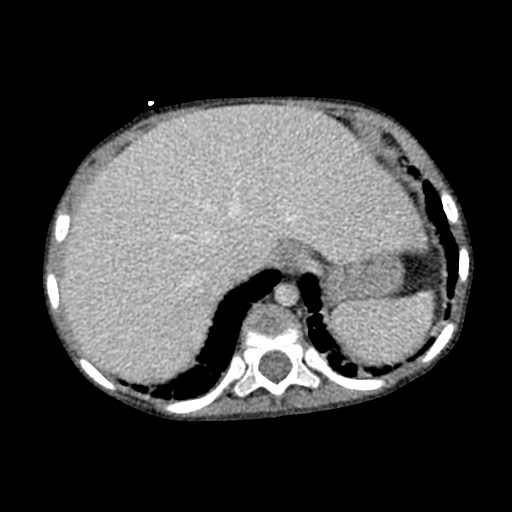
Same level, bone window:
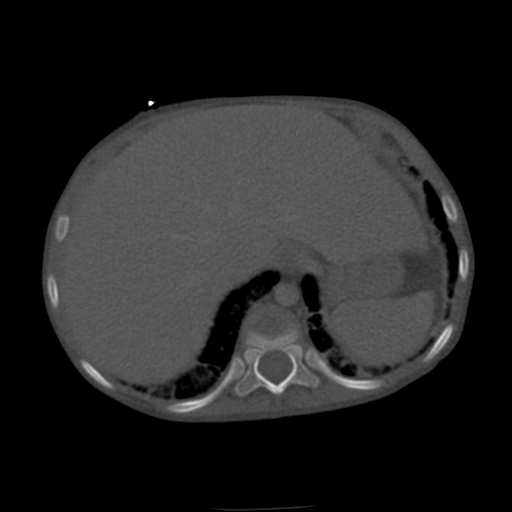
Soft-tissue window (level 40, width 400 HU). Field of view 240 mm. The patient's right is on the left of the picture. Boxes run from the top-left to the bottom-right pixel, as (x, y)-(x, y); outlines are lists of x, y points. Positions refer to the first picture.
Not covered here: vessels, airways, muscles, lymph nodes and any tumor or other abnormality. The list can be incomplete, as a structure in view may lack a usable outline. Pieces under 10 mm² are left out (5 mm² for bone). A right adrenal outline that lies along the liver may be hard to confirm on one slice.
Axial CT image, 4-year-old boy, IV and oral contrast given.
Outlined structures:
- Spinal canal: (260, 351)-(290, 381)
- Right lung: outline (270, 270) (276, 272) (279, 278) (268, 291) (247, 301) (233, 350) (225, 366) (223, 368) (217, 366) (217, 372) (202, 385) (184, 382) (175, 394) (168, 398) (155, 395) (153, 392) (159, 385) (175, 379) (196, 366) (208, 365) (200, 357) (210, 337) (221, 304) (233, 290) (239, 289) (253, 278)
- Left lung: (301, 275)-(319, 310); outline (427, 184) (433, 189) (441, 203) (441, 209) (445, 215) (447, 229) (457, 249) (457, 274) (452, 282) (449, 281) (450, 271) (448, 269) (448, 257) (446, 246) (442, 241) (440, 230) (434, 223) (434, 219) (430, 216) (428, 212) (426, 193) (424, 190)
- Esophagus: (281, 241)-(300, 260)
- Liver: outline (246, 104) (312, 109) (340, 123) (405, 191) (421, 222) (427, 249) (423, 252) (376, 253) (340, 264) (327, 259) (306, 243) (287, 237) (268, 252) (264, 266) (234, 283) (218, 299) (197, 355) (190, 365) (158, 382) (134, 382) (118, 377) (82, 351) (62, 304) (64, 259) (78, 201) (111, 160) (154, 126) (203, 110)
- Spleen: outline (428, 288) (433, 294) (434, 310) (426, 336) (416, 350) (398, 362) (369, 364) (354, 359) (332, 328) (332, 311) (342, 302) (376, 297) (401, 298)
- Stomach: outline (381, 255) (392, 255) (400, 261) (403, 280) (399, 288) (383, 295) (345, 298) (334, 305) (328, 304) (325, 286) (327, 278) (333, 270) (356, 260)
- Bones: (47, 275)-(58, 307); (56, 215)-(69, 240); outline (81, 360) (85, 360) (88, 362) (113, 387) (106, 387) (95, 380) (83, 368); outline (289, 328) (296, 332) (294, 343) (301, 347) (301, 363) (318, 379) (315, 386) (290, 383) (280, 395) (276, 395) (261, 385) (243, 395) (238, 395) (234, 388) (244, 376) (242, 374) (232, 379) (209, 403) (198, 409) (182, 413) (168, 409) (169, 406) (179, 402) (202, 398) (216, 389) (236, 357) (243, 362) (243, 373) (245, 374) (249, 365) (244, 358) (244, 353) (252, 347) (246, 342) (249, 332) (274, 338) with a hole (273, 349) (284, 351) (293, 365) (289, 374) (278, 384) (265, 378) (257, 369) (261, 355); outline (309, 349) (313, 349) (318, 356) (325, 362) (330, 370) (339, 376) (356, 380) (378, 380) (381, 381) (381, 384) (376, 388) (367, 390) (347, 388) (334, 381) (321, 370) (311, 366) (307, 362) (305, 355); outline (449, 324) (453, 327) (453, 329) (448, 340) (436, 354) (430, 359) (424, 361) (424, 358) (435, 343) (439, 335) (444, 328); (442, 195)-(457, 221); (459, 249)-(468, 279)
- Skin surface: outline (251, 96) (312, 96) (360, 102) (391, 116) (416, 138) (455, 196) (467, 231) (471, 273) (461, 330) (449, 351) (429, 370) (370, 401) (262, 419) (186, 421) (159, 417) (123, 403) (97, 388) (78, 370) (64, 349) (48, 314) (43, 290) (43, 256) (50, 220) (66, 185) (84, 157) (134, 117) (180, 102)